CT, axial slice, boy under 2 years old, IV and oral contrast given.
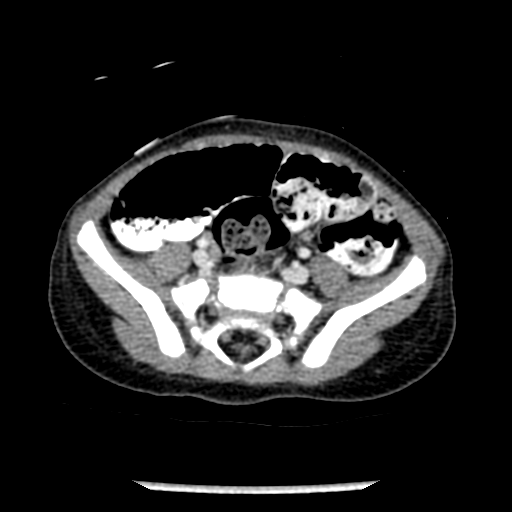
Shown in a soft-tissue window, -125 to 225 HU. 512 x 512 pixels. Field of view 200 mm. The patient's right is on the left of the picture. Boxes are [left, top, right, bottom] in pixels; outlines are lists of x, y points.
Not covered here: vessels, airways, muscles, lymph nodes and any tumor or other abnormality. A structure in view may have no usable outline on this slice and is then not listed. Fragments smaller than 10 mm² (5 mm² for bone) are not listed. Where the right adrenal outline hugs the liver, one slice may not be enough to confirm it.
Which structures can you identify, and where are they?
The large intestine is at outline 234,141 269,142 286,151 315,154 367,174 377,190 394,205 403,224 390,266 370,276 349,273 316,249 320,223 302,229 280,249 236,265 222,265 210,255 210,239 204,231 193,240 172,241 147,252 129,249 115,239 108,225 109,205 120,188 140,169 171,152. Bones at outline 88,221 93,223 99,238 114,261 134,280 157,295 165,312 176,327 183,344 184,351 178,356 170,356 160,349 155,330 142,305 118,281 101,268 78,243 77,236 82,226; outline 200,278 205,280 209,291 203,302 195,309 193,313 193,319 191,320 184,315 181,309 174,301 171,291 174,288 178,288 181,285 181,283 185,285; outline 218,323 228,324 230,326 218,335 216,343 230,360 232,363 231,364 228,364 218,358 211,350 206,348 198,340 195,339 191,332 191,329 195,326 204,334; outline 241,275 262,277 279,282 282,288 276,298 275,304 277,307 285,300 287,292 292,288 321,307 300,333 295,332 296,321 294,317 283,308 279,311 274,308 266,312 233,309 224,305 218,299 218,279 220,276; [231, 318, 258, 327]; outline 266,329 269,329 274,337 280,342 282,347 281,351 273,357 270,357 265,361 246,370 244,366 261,356 269,349 271,345 270,337 264,332 264,330; outline 415,256 424,265 425,279 423,282 355,319 341,333 327,359 320,366 309,367 302,361 312,341 338,310 362,302 380,292 398,277. The skin surface is at outline 219,116 243,116 303,125 334,134 387,169 433,216 451,253 455,326 445,354 423,377 396,393 364,402 283,399 229,406 152,395 121,387 87,369 69,352 56,330 48,300 52,251 67,212 83,194 145,146 190,124.